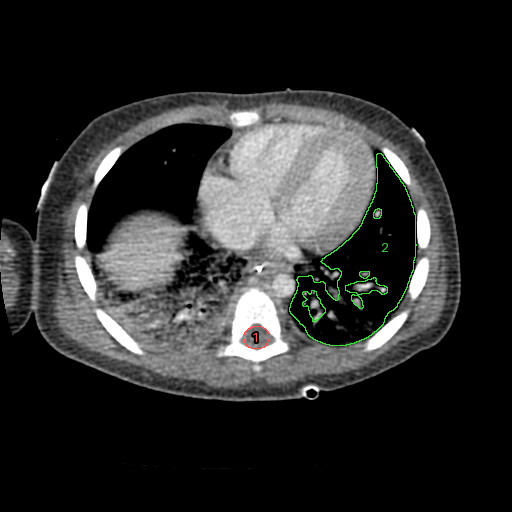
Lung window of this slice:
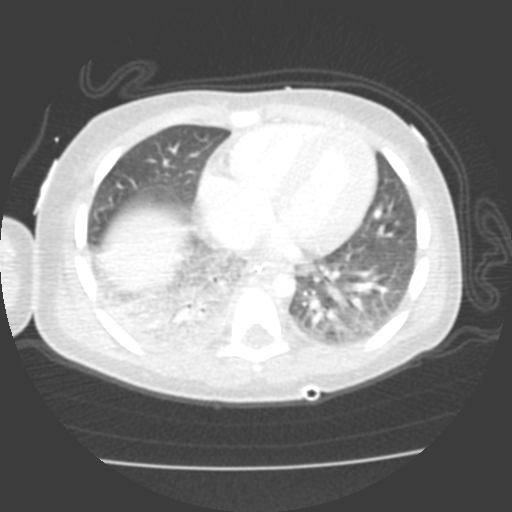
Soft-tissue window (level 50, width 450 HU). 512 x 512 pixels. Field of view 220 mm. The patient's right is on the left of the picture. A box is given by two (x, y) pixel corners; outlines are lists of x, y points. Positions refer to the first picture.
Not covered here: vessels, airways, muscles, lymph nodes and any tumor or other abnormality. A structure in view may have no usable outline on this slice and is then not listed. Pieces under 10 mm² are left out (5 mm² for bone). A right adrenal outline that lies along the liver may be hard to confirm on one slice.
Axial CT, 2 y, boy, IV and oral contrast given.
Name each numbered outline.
1: spinal canal
2: left lung
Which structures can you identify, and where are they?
- Right lung: outline (177, 124) (217, 126) (230, 132) (205, 163) (190, 208) (178, 211) (150, 205) (135, 207) (111, 225) (98, 247) (90, 246) (88, 215) (104, 177) (132, 146); outline (92, 255) (127, 269) (131, 274) (132, 290) (163, 283) (165, 281) (159, 271) (171, 262) (186, 258) (195, 265) (193, 271) (200, 271) (210, 279) (223, 266) (231, 266) (234, 272) (232, 279) (242, 277) (244, 283) (222, 324) (220, 341) (215, 346) (185, 353) (168, 353) (143, 339) (122, 307) (111, 310) (102, 305) (89, 264)
- Liver: outline (150, 211) (158, 212) (180, 225) (183, 233) (181, 257) (177, 271) (169, 283) (150, 291) (133, 293) (122, 289) (108, 277) (101, 263) (102, 251) (108, 237) (119, 224)
- Heart: outline (271, 123) (303, 123) (344, 130) (362, 139) (373, 156) (375, 182) (361, 218) (342, 241) (319, 257) (283, 262) (234, 251) (214, 237) (198, 207) (200, 184) (213, 155) (234, 137) (256, 126)
- Spinal canal: (243, 326)-(269, 348)
- Esophagus: (252, 260)-(270, 279)
- Left lung: outline (377, 153) (383, 155) (403, 183) (413, 207) (416, 244) (413, 270) (397, 306) (387, 314) (376, 331) (354, 343) (325, 344) (310, 337) (289, 311) (298, 285) (296, 279) (311, 275) (315, 282) (325, 283) (325, 289) (334, 299) (338, 298) (337, 280) (341, 272) (320, 261) (361, 224) (376, 190) with a hole (374, 277) (377, 284) (387, 288) (385, 293) (371, 290) (358, 294) (345, 289) (346, 285) with a hole (312, 290) (325, 309) (313, 321) (308, 306) (302, 304) (307, 299) (302, 293) (310, 294)
- Bones: (75, 205)-(86, 247); (75, 256)-(95, 299); (95, 148)-(120, 184); outline (96, 310) (101, 310) (108, 315) (137, 344) (142, 352) (136, 353) (121, 344) (100, 321) (97, 316); outline (251, 288) (262, 292) (271, 301) (280, 328) (280, 339) (287, 345) (285, 351) (259, 361) (246, 359) (238, 355) (220, 354) (232, 342) (232, 322) (235, 317) (236, 305) (240, 298) with a hole (255, 322) (260, 323) (276, 339) (272, 344) (258, 350) (247, 347) (239, 342) (244, 332); (231, 112)-(257, 125); outline (404, 312) (406, 314) (406, 317) (392, 336) (379, 347) (367, 349) (368, 342) (385, 325); (384, 148)-(410, 184); (409, 258)-(428, 298); (417, 210)-(430, 247)
- Skin surface: outline (277, 90) (330, 91) (369, 101) (405, 122) (425, 143) (449, 196) (460, 264) (457, 309) (450, 326) (437, 342) (386, 371) (345, 387) (285, 400) (226, 401) (165, 393) (108, 375) (67, 357) (38, 332) (11, 319) (1, 304) (1, 224) (24, 223) (33, 217) (51, 169) (93, 120) (126, 104) (167, 94)